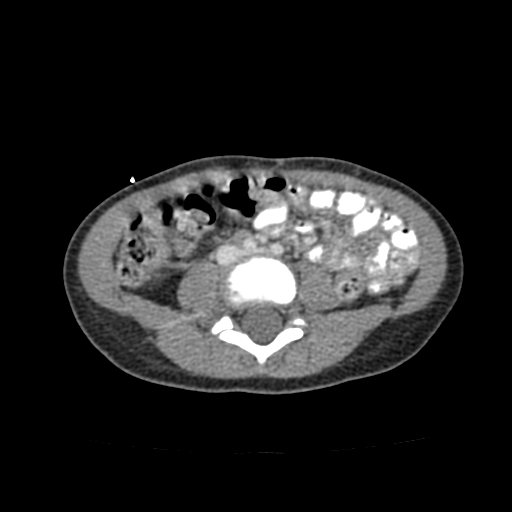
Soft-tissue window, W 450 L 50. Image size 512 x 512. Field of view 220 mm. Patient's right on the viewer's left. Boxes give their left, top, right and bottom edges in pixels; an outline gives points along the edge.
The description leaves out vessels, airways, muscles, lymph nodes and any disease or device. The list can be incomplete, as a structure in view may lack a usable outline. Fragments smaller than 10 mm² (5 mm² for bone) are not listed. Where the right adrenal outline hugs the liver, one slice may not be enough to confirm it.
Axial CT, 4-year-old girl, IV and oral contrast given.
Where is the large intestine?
Outline (270, 173) (278, 173) (284, 178) (283, 189) (272, 203) (229, 237) (186, 265) (169, 269) (143, 285) (130, 288) (122, 282) (117, 266) (118, 246) (126, 226) (141, 212) (187, 187) (229, 176) (261, 177); left=335, top=268, right=367, bottom=302.
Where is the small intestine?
Outline (292, 182) (307, 187) (360, 192) (391, 208) (419, 239) (421, 260) (417, 270) (393, 289) (371, 295) (366, 290) (369, 276) (359, 265) (329, 270) (296, 254) (275, 236) (254, 229) (253, 221) (273, 206).
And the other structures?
- Bones: outline (225, 316) (230, 319) (233, 330) (245, 334) (255, 344) (261, 346) (268, 345) (281, 332) (290, 327) (300, 328) (303, 334) (301, 337) (292, 340) (282, 346) (269, 355) (262, 363) (260, 363) (252, 353) (238, 345) (224, 341) (219, 337) (218, 332) (216, 334) (212, 332) (214, 325); left=229, top=258, right=295, bottom=303; left=295, top=320, right=303, bottom=323
- Skin surface: outline (223, 155) (266, 158) (313, 156) (344, 160) (394, 178) (429, 201) (456, 236) (462, 257) (462, 280) (453, 306) (428, 341) (410, 358) (387, 371) (320, 389) (285, 394) (181, 389) (133, 376) (107, 359) (81, 329) (66, 294) (64, 259) (72, 236) (95, 207) (125, 186) (178, 164)